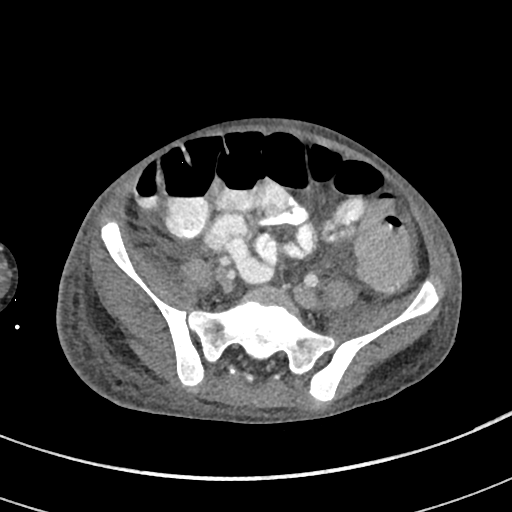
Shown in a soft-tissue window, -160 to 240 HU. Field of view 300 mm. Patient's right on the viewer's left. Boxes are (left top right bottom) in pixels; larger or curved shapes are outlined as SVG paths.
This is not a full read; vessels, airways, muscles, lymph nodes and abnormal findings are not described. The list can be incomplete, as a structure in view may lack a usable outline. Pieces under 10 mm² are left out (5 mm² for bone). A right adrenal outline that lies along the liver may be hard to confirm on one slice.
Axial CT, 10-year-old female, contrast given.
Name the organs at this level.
Large intestine and small intestine.
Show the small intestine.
Outline M264 179L288 192L306 208L318 234L327 217L343 200L364 197L367 201L354 235L331 243L320 235L317 248L310 257H282L270 281L252 286L243 281L228 253L211 251L201 236L211 218L208 194L216 180L229 191H249Z with a hole M280 224L293 225L297 231L295 236L279 242L257 228Z; about 31.4 cm² on this slice.
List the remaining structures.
Large intestine: outline M252 129L263 130L266 135L273 131L294 134L333 148L343 156L374 165L404 204L415 228L419 271L414 283L395 296L377 295L364 286L356 271L355 250L360 221L369 199L365 195H344L325 182L296 190L280 185L266 174L250 189L233 190L225 187L217 177L205 195L209 206L208 221L197 237L188 240L170 237L140 211L134 199V183L143 168L157 155L193 138Z; about 67.2 cm² on this slice
Skeleton: outline M111 222L117 225L131 266L146 287L160 301L185 312V323L189 338L203 370V376L196 384L187 385L182 382L178 375L172 335L161 310L150 295L111 256L101 234L102 228Z; outline M250 301L284 308L311 332L332 339L333 346L301 373L290 368L288 354L283 349L266 357H256L238 342L228 344L215 360H209L204 353L201 338L190 327L189 316L193 312L221 313Z; (230 368 234 373); (246 375 252 380); (272 372 283 382); outline M426 282H429L433 286L438 298L428 311L393 325L361 346L344 370L330 399L323 401L310 393L312 378L330 363L336 350L344 342L374 332L399 317L413 302Z
Outer skin contour: (1 246 17 308); outline M252 117L300 120L342 134L398 173L425 199L449 233L459 260L461 305L453 344L431 372L394 396L324 419L245 425L157 415L117 405L94 391L76 373L58 338L56 305L60 278L78 230L100 194L130 168L206 126Z